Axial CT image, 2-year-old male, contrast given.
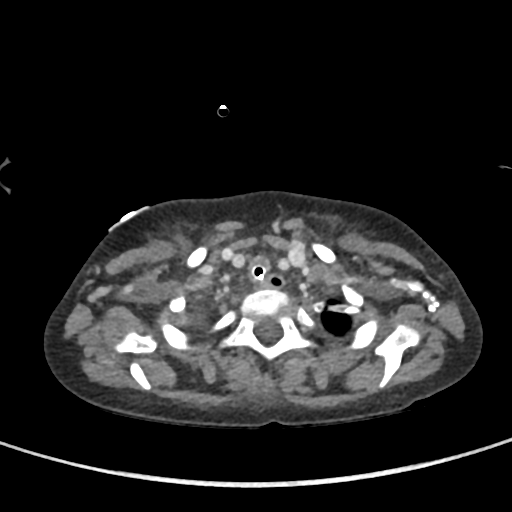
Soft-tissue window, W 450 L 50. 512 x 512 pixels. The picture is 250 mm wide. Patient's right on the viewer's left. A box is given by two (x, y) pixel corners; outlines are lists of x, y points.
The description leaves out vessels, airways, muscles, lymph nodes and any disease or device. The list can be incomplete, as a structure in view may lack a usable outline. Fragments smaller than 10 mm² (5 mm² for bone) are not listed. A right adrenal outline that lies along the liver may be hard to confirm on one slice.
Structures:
Esophagus: (254, 273)-(285, 288)
Spinal canal: (256, 323)-(281, 344)
Bones: (116, 332)-(156, 352); (130, 363)-(150, 389); (162, 324)-(186, 348); (170, 297)-(185, 311); (187, 247)-(205, 266); (215, 312)-(234, 329); outline (283, 317) (288, 317) (293, 322) (299, 335) (304, 340) (309, 342) (308, 345) (304, 347) (291, 348) (271, 358) (268, 358) (249, 345) (228, 345) (224, 342) (236, 330) (242, 318) (247, 318) (253, 322) (252, 333) (256, 339) (265, 348) (269, 348) (275, 345) (284, 335) (280, 322) (280, 319); (242, 290)-(286, 313); (298, 308)-(313, 326); (313, 244)-(335, 262); (342, 285)-(362, 313); (352, 321)-(376, 348); outline (399, 325) (403, 325) (416, 332) (418, 335) (418, 340) (416, 344) (410, 345) (403, 350) (398, 368) (386, 383) (383, 386) (380, 386) (380, 383) (384, 376) (385, 359) (382, 355) (377, 354) (375, 352) (375, 349)
Skin surface: outline (260, 190) (296, 192) (364, 204) (394, 216) (416, 232) (453, 271) (477, 313) (481, 325) (481, 347) (472, 367) (446, 389) (391, 415) (315, 427) (269, 425) (252, 429) (190, 427) (117, 415) (89, 405) (56, 378) (44, 351) (46, 326) (74, 277) (109, 230) (152, 204)